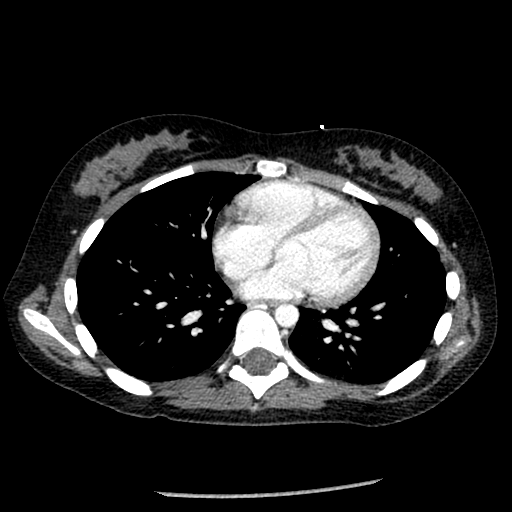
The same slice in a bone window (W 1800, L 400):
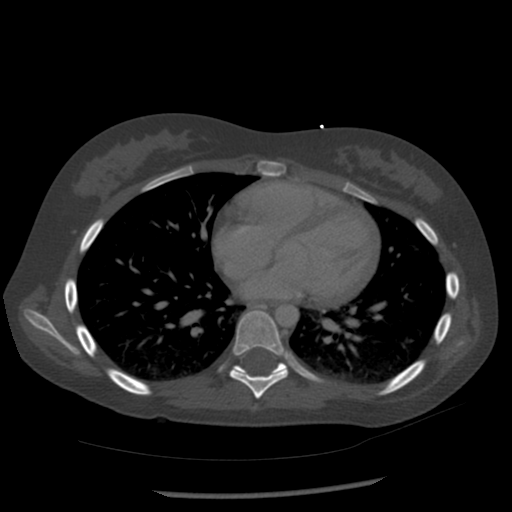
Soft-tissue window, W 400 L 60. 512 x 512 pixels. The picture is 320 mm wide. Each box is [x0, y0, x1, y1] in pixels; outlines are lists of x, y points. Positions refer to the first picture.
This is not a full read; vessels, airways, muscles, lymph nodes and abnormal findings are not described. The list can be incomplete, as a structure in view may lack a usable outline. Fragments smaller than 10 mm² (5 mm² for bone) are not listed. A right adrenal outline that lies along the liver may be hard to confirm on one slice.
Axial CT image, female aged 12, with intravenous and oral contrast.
Anatomy:
The right breast is at outline 162,125 194,128 200,131 209,143 201,152 191,157 176,154 150,157 127,182 100,201 85,199 73,190 73,176 86,157 135,134. Right lung at outline 203,172 255,177 221,206 213,220 209,238 206,223 213,211 209,202 205,209 207,215 199,226 199,237 209,243 213,270 229,291 223,303 241,308 233,315 235,325 231,339 206,367 175,377 146,379 115,362 82,319 78,305 78,269 106,223 132,199 173,180 with a hole 130,259 139,271 137,274 128,267 with a hole 144,287 153,294 144,294 141,291 with a hole 162,299 169,303 162,310 156,310 153,305 with a hole 198,308 205,312 198,324 204,332 193,338 187,327 179,328 177,323 187,311 with a hole 168,322 175,323 176,327 167,329 164,326. Heart: outline 275,179 308,182 351,200 361,206 374,223 379,236 375,267 364,285 344,303 314,306 279,299 249,299 238,293 218,268 213,244 227,208 251,184. Spinal canal: outline 254,347 265,348 274,355 276,361 274,366 268,373 253,375 245,369 243,365 243,357 248,350. Esophagus: [265, 301, 281, 309]. Left lung: outline 370,204 407,219 433,247 445,274 445,301 426,345 408,365 382,380 358,376 352,371 347,358 348,371 334,371 324,366 319,357 313,363 308,362 290,346 290,337 300,317 307,314 317,328 326,332 321,337 325,345 335,344 343,354 347,347 358,356 353,342 361,342 364,338 352,331 361,324 356,316 358,306 353,301 376,273 382,249 380,229 366,208 with a hole 383,300 387,302 379,312 383,318 375,321 367,308; [330, 313, 341, 321]. Left breast at outline 345,143 384,146 413,160 437,183 443,198 437,203 425,204 396,191 371,185 352,177 332,162 334,151. Skeleton at outline 26,309 33,310 45,316 51,322 59,334 66,341 74,346 79,351 79,353 77,355 74,354 56,338 47,332 35,327 24,315 24,311; outline 69,278 71,278 75,282 77,296 74,310 71,313 68,311 64,299 64,285; outline 79,324 83,325 86,328 96,345 96,350 93,357 85,351 77,338 75,327; outline 99,219 103,220 103,224 100,230 89,246 84,251 80,252 79,245 83,235 86,230 96,220; outline 109,368 116,369 143,382 147,385 151,392 147,395 141,395 125,390 110,378 106,371; outline 190,165 193,170 192,173 170,179 150,189 144,191 141,190 146,184 152,180; outline 280,362 284,363 287,367 288,373 286,377 271,385 258,398 255,397 252,391 245,384 234,379 229,374 233,366 238,365 251,376 266,376; outline 253,309 262,309 271,317 280,335 279,339 283,348 289,352 302,367 322,381 318,382 304,377 289,365 282,355 277,355 260,346 252,347 239,355 234,354 232,350 236,341 236,332 240,319 245,313; outline 261,160 279,162 285,166 285,171 278,176 265,176 258,171 258,163; outline 346,182 349,182 366,192 373,197 377,202 373,203 351,193 343,191 342,188; outline 419,360 424,360 425,364 423,369 412,380 389,393 378,393 394,377; outline 417,218 421,218 435,232 438,238 438,242 436,244 432,243 417,227 415,223 415,220; outline 445,313 449,313 451,315 451,323 445,337 438,344 436,343 434,338 434,331 440,318; outline 450,272 456,273 460,284 458,294 455,298 450,297 446,290 446,276. Outer skin contour at outline 156,114 206,116 262,132 320,128 374,130 399,138 431,157 468,200 491,259 497,298 497,327 491,349 482,363 464,383 432,408 405,421 380,426 300,423 249,427 136,417 87,399 37,372 23,358 17,346 4,304 4,292 44,199 62,168 90,140 128,120.